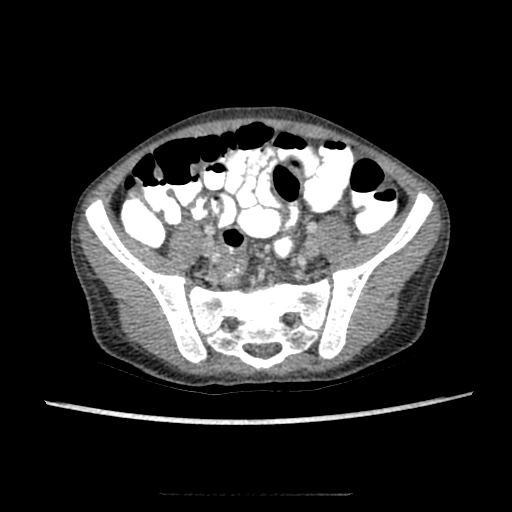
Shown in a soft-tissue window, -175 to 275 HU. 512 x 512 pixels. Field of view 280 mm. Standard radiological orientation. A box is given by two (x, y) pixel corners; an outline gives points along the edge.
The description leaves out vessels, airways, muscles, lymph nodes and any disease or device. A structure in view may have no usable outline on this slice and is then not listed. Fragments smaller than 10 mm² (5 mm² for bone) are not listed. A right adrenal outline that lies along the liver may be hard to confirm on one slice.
Pediatric CT, axial slice, 8-year-old male, IV and oral contrast given.
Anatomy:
Small intestine: outline (322, 139) (345, 142) (358, 151) (349, 174) (349, 208) (346, 210) (327, 213) (309, 210) (304, 203) (303, 170) (293, 157) (279, 159) (269, 174) (271, 188) (285, 210) (281, 229) (273, 235) (253, 237) (234, 224) (215, 228) (194, 221) (172, 191) (174, 187) (187, 185) (199, 164) (258, 148) (305, 152)
Large intestine: outline (257, 120) (278, 131) (303, 136) (307, 140) (306, 147) (231, 149) (222, 156) (199, 162) (188, 181) (174, 183) (169, 189) (179, 206) (181, 220) (161, 245) (146, 245) (124, 229) (119, 218) (120, 196) (130, 170) (144, 153) (176, 137) (214, 134); (206, 228)-(245, 285); (272, 163)-(302, 261); outline (370, 158) (381, 165) (394, 185) (399, 196) (400, 209) (395, 218) (382, 229) (372, 233) (362, 233) (356, 228) (352, 216) (350, 183) (355, 164) (361, 159)
Bones: outline (419, 193) (430, 199) (431, 209) (412, 237) (383, 259) (368, 276) (350, 316) (341, 349) (330, 358) (320, 354) (324, 318) (315, 330) (316, 338) (305, 349) (267, 368) (256, 368) (235, 355) (216, 350) (207, 341) (215, 332) (204, 333) (195, 323) (206, 355) (198, 362) (183, 356) (153, 292) (103, 244) (86, 216) (88, 207) (101, 200) (118, 239) (134, 257) (155, 273) (178, 275) (185, 280) (183, 286) (190, 313) (193, 310) (189, 294) (196, 286) (210, 291) (250, 294) (280, 284) (308, 285) (327, 279) (330, 287) (326, 317) (334, 287) (334, 272) (355, 268) (379, 253) (415, 209) with a hole (285, 313) (298, 314) (301, 323) (296, 328) (289, 328) (281, 321) with a hole (224, 317) (237, 320) (238, 326) (233, 332) (224, 332) (219, 327) with a hole (270, 341) (279, 342) (282, 350) (268, 359) (254, 358) (241, 347) (246, 342)
Skin surface: outline (256, 107) (294, 108) (325, 118) (401, 161) (438, 190) (447, 207) (450, 234) (425, 325) (415, 342) (397, 355) (330, 381) (187, 386) (153, 377) (110, 356) (94, 337) (72, 262) (70, 232) (74, 210) (85, 189) (101, 173) (173, 125) (214, 109)